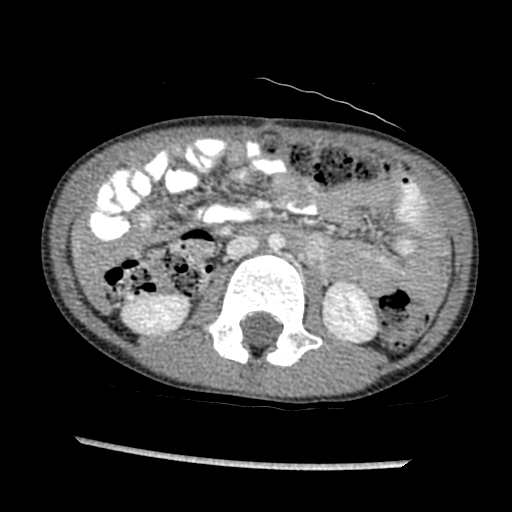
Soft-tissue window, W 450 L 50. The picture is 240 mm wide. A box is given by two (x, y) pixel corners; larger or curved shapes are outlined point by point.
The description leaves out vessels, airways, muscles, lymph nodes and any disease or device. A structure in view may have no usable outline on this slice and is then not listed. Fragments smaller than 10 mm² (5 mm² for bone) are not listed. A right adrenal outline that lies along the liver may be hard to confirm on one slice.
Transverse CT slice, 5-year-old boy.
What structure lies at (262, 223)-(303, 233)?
Duodenum.
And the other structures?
- Liver: outline (79, 214) (84, 214) (86, 219) (90, 254) (89, 263) (95, 285) (109, 304) (109, 309) (106, 312) (99, 310) (89, 300) (80, 284) (74, 266) (72, 254) (72, 230) (76, 216)
- Small intestine: outline (220, 137) (262, 141) (268, 154) (283, 163) (306, 185) (319, 191) (329, 191) (357, 180) (378, 178) (395, 160) (398, 161) (424, 189) (443, 220) (451, 249) (448, 282) (437, 290) (398, 289) (372, 296) (352, 281) (333, 280) (310, 267) (303, 257) (306, 229) (302, 224) (290, 221) (185, 225) (121, 245) (102, 244) (94, 239) (87, 220) (88, 200) (98, 180) (113, 164) (156, 146)
- Large intestine: outline (185, 227) (207, 228) (220, 238) (223, 245) (217, 271) (203, 293) (192, 296) (179, 291) (144, 291) (124, 300) (119, 306) (114, 305) (95, 280) (92, 258) (96, 250) (101, 246) (122, 248); outline (271, 136) (356, 144) (382, 152) (389, 156) (391, 161) (381, 175) (350, 179) (328, 190) (318, 189) (308, 184) (284, 161) (269, 152) (267, 141); outline (402, 290) (415, 291) (429, 296) (434, 301) (433, 318) (423, 333) (405, 349) (388, 351) (381, 345) (379, 340) (379, 321) (375, 304) (381, 296)
- Right kidney: (120, 292)-(189, 334)
- Left kidney: outline (338, 281) (348, 282) (358, 287) (369, 298) (377, 321) (377, 330) (371, 339) (355, 343) (346, 342) (331, 334) (324, 325) (321, 318) (322, 301) (329, 286)
- Bones: outline (269, 255) (285, 260) (301, 276) (304, 300) (301, 323) (305, 331) (322, 342) (286, 366) (267, 359) (268, 354) (277, 349) (276, 343) (283, 330) (283, 324) (268, 311) (247, 313) (239, 322) (240, 343) (248, 354) (244, 363) (221, 356) (214, 348) (214, 338) (208, 330) (222, 311) (228, 285) (237, 268) (243, 262)
- Skin surface: outline (199, 115) (301, 118) (366, 126) (405, 140) (445, 166) (469, 202) (478, 238) (473, 300) (462, 326) (450, 343) (422, 369) (371, 396) (335, 403) (296, 404) (171, 387) (122, 365) (84, 339) (56, 305) (42, 266) (42, 226) (56, 185) (76, 160) (111, 138) (155, 122)